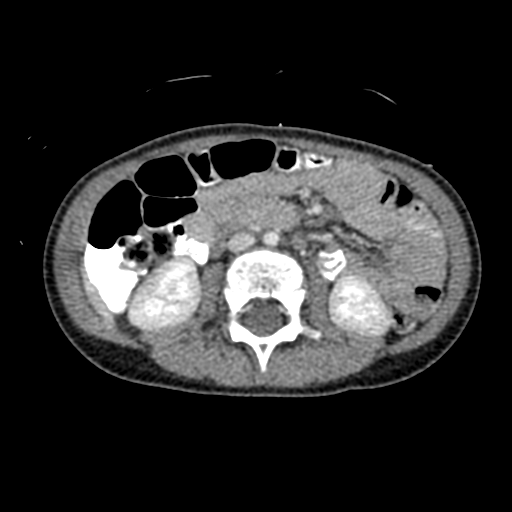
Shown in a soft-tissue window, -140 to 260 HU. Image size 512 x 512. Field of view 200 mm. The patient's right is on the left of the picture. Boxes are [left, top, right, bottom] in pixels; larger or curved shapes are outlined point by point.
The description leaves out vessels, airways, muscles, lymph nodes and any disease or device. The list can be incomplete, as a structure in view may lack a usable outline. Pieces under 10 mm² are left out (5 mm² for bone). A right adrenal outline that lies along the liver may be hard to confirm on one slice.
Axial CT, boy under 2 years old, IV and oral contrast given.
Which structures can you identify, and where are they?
- Liver: outline 80,259 87,277 111,318 112,325 109,324 96,312 88,300 79,271
- Small intestine: outline 250,136 271,138 283,145 325,156 356,160 409,186 425,201 441,226 448,260 445,284 418,281 409,289 384,300 374,283 356,271 343,272 333,283 328,282 314,258 318,249 327,243 343,246 379,268 386,269 389,264 386,252 377,242 334,221 327,221 319,228 302,227 295,231 262,229 248,224 230,237 220,257 202,265 187,253 171,255 172,236 165,229 149,226 144,221 144,193 131,177 131,172 140,162 158,154 199,151 216,142; about 43.6 cm² on this slice
- Large intestine: outline 124,177 128,177 141,192 144,225 166,233 171,238 171,247 167,257 139,283 127,309 115,315 88,277 85,246 97,202 112,184; outline 421,283 441,288 444,292 443,300 439,308 418,327 406,333 396,333 393,330 393,315 387,301 395,295 409,292; about 13.8 cm² on this slice
- Right kidney: outline 177,256 187,256 195,264 201,294 194,314 189,319 156,330 142,329 133,325 128,317 128,310 137,288 158,266; about 6.0 cm² on this slice
- Left kidney: outline 346,273 355,273 366,278 387,307 391,318 387,329 380,336 365,337 358,335 340,327 330,318 328,298 339,277; about 4.6 cm² on this slice
- Skeleton: outline 259,250 276,252 293,259 301,269 302,280 299,287 304,290 298,311 299,323 304,329 294,339 280,341 273,347 263,371 254,349 244,341 234,341 231,338 229,326 232,320 252,334 266,337 286,326 291,321 291,316 281,301 269,295 251,297 233,317 224,293 229,286 227,273 233,262 246,253
- Outer skin contour: outline 211,125 301,127 331,132 396,150 439,172 459,194 469,212 481,258 475,305 464,329 450,348 426,369 397,383 324,396 280,398 206,395 143,385 102,370 79,352 54,317 43,278 45,243 60,203 80,178 107,160 169,134